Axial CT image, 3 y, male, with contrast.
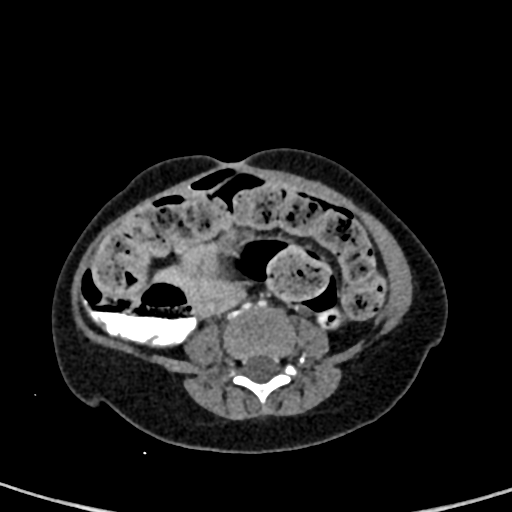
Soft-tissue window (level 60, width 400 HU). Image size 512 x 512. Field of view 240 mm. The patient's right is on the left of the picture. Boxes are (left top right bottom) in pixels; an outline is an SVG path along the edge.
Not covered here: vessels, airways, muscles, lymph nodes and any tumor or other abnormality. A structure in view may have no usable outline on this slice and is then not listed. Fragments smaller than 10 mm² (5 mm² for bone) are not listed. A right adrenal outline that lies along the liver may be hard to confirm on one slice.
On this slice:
The large bowel is at outline M220 166L232 167L236 173L257 171L330 198L352 210L367 234L376 268L385 281L383 306L367 319L348 318L336 329L322 328L317 322V313L303 305L285 303L265 284L252 283L237 273L232 264L233 252L240 242L258 236L288 239L317 251L329 262L337 278L334 310L341 306L343 285L336 257L312 238L291 235L279 227L259 230L234 226L180 253L172 251L164 257L154 256L149 264L146 286L154 281H166L182 287L189 296L197 326L187 339L176 346L157 347L118 339L101 330L85 311L79 294L80 275L89 264L94 269V257L100 242L146 202L170 190L190 192L185 187L188 182Z. Small bowel: outline M232 228H245L255 233L239 240L228 255L218 253L217 263L221 276L225 280L240 283L247 291V295L226 311L200 319L188 291L182 285L164 279L151 280V277L156 271L175 263L179 256L189 249L208 243Z. Bone: outline M280 374L289 376L290 380L287 383L273 389L266 396L263 402L249 388L244 385L237 384L233 381V379L239 375L246 377L254 383L264 384Z. The body surface (skin) is at outline M276 148L312 152L349 170L411 229L435 262L445 288L447 320L440 340L410 387L382 416L345 435L300 449L259 454L217 453L179 447L156 439L111 411L77 397L66 384L58 366L52 338L51 309L64 262L88 223L132 179L159 162L182 156H204L223 164H233L258 152Z.